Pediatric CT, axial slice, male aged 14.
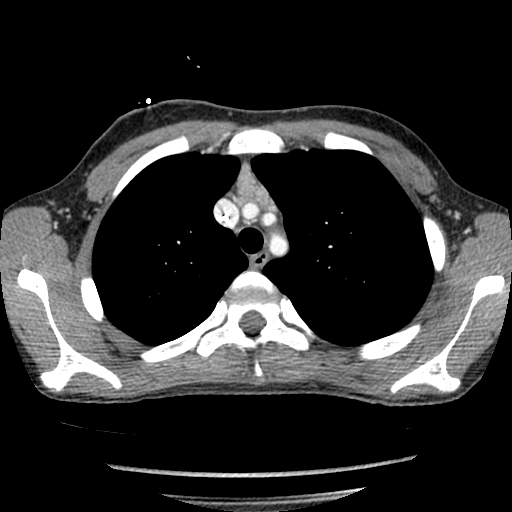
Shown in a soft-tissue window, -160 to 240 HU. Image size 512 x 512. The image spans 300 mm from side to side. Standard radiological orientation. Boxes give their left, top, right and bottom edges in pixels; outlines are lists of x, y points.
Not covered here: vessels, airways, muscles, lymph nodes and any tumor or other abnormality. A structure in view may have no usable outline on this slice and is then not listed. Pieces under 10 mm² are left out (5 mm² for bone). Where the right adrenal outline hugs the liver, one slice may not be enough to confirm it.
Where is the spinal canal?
At left=238, top=310, right=266, bottom=332.
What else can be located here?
Right lung: outline (189, 153) (231, 156) (239, 163) (235, 179) (215, 201) (211, 213) (219, 225) (232, 232) (247, 266) (223, 290) (202, 321) (174, 339) (157, 344) (145, 343) (119, 328) (106, 315) (92, 269) (94, 244) (102, 221) (116, 199) (145, 168) (162, 158); 72.1 cm²
Left lung: outline (297, 150) (352, 150) (366, 154) (390, 174) (415, 209) (433, 270) (425, 298) (413, 316) (398, 329) (349, 345) (325, 339) (301, 317) (292, 300) (264, 272) (269, 262) (291, 253) (290, 240) (284, 226) (284, 214) (254, 172) (252, 161) (263, 154) (289, 154); 85.6 cm²
Esophagus: left=251, top=251, right=268, bottom=267
Bones: outline (23, 269) (38, 273) (44, 279) (52, 319) (67, 344) (80, 355) (114, 374) (121, 385) (118, 388) (114, 387) (106, 379) (87, 371) (74, 372) (58, 390) (44, 383) (41, 376) (44, 372) (52, 371) (57, 367) (60, 358) (60, 347) (49, 323) (41, 298) (35, 292) (21, 287) (17, 282) (17, 277); left=81, top=279, right=102, bottom=320; outline (181, 138) (185, 138) (187, 141) (187, 149) (176, 153) (170, 153) (155, 159) (135, 174) (117, 193) (114, 193) (116, 186) (125, 173) (142, 156) (163, 144); outline (282, 299) (291, 303) (307, 329) (287, 321) (281, 311) (277, 315) (287, 328) (304, 335) (307, 341) (306, 349) (297, 349) (269, 339) (261, 341) (261, 331) (267, 323) (266, 319) (258, 310) (249, 309) (238, 319) (238, 326) (253, 345) (240, 347) (240, 344) (224, 343) (207, 356) (197, 352) (202, 338) (226, 323) (228, 315) (225, 314) (220, 323) (205, 330) (195, 344) (182, 353) (153, 362) (147, 361) (142, 355) (183, 336) (200, 325) (222, 301) (228, 308) (231, 305) (256, 303) (273, 303) (278, 306); left=230, top=129, right=282, bottom=153; outline (246, 272) (257, 272) (270, 282) (272, 288) (269, 291) (263, 286) (254, 285) (251, 283) (243, 285) (239, 288) (234, 288) (232, 286) (234, 281) (240, 275); left=256, top=365, right=261, bottom=375; outline (329, 133) (345, 136) (356, 140) (364, 144) (370, 150) (370, 152) (369, 153) (354, 148) (327, 147) (325, 145) (325, 137); outline (414, 326) (418, 327) (418, 331) (416, 334) (403, 347) (393, 353) (374, 359) (367, 358) (363, 355) (365, 352) (364, 350) (369, 343) (402, 332); outline (491, 275) (500, 275) (503, 278) (504, 286) (502, 290) (482, 296) (476, 302) (471, 309) (463, 330) (453, 343) (445, 359) (446, 371) (450, 377) (458, 379) (458, 385) (452, 390) (442, 390) (430, 383) (420, 382) (408, 384) (394, 392) (392, 391) (392, 386) (398, 380) (438, 355) (453, 339) (468, 312) (475, 285) (481, 278); left=424, top=219, right=444, bottom=269
Skin surface: outline (169, 99) (203, 100) (256, 110) (310, 105) (348, 105) (373, 110) (413, 131) (458, 183) (505, 209) (510, 215) (510, 300) (491, 355) (475, 384) (452, 401) (406, 407) (315, 394) (185, 395) (128, 403) (75, 403) (44, 394) (33, 381) (20, 355) (1, 299) (1, 215) (16, 201) (65, 176) (120, 116) (139, 106)